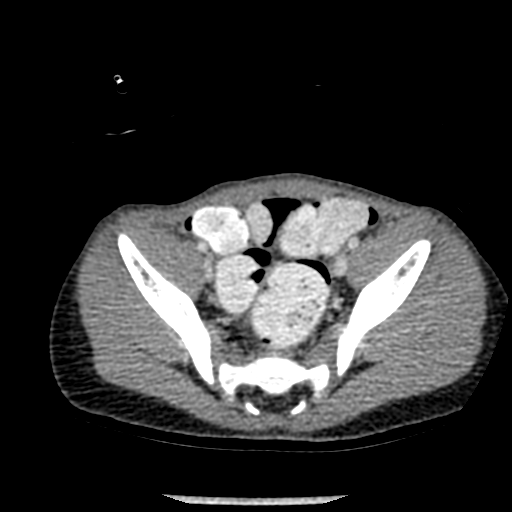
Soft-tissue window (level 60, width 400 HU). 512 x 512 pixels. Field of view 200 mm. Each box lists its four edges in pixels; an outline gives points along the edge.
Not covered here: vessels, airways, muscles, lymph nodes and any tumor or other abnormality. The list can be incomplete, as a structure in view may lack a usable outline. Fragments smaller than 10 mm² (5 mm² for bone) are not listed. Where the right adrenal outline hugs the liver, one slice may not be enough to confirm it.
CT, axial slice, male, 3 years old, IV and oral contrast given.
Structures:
[{"structure": "large intestine", "location": ["outline (264, 195) (316, 199) (344, 196) (370, 203) (380, 214) (376, 227) (352, 234) (344, 246) (328, 259) (332, 290) (327, 307) (303, 344) (282, 351) (261, 347) (241, 315) (227, 315) (220, 309) (214, 298) (215, 256) (212, 248) (204, 239) (178, 229) (183, 215) (198, 206) (240, 205)"]},
{"structure": "bones", "location": ["outline (121, 234) (130, 239) (156, 271) (192, 301) (210, 338) (212, 383) (202, 377) (183, 340) (159, 316) (138, 289) (120, 253) (118, 238)", "outline (274, 356) (287, 359) (307, 370) (325, 364) (329, 375) (327, 383) (319, 395) (314, 397) (316, 390) (313, 382) (308, 378) (293, 383) (279, 393) (271, 393) (257, 384) (241, 382) (233, 389) (233, 398) (231, 400) (227, 398) (226, 391) (219, 379) (219, 368) (223, 363) (233, 367) (244, 367) (258, 359)", "left=245, top=402, right=260, bottom=416", "left=289, top=401, right=306, bottom=417", "outline (420, 240) (429, 242) (429, 252) (415, 283) (396, 310) (364, 334) (348, 366) (339, 375) (338, 340) (343, 332) (342, 329) (349, 322) (358, 296) (363, 288)"]},
{"structure": "skin surface", "location": ["outline (282, 173) (330, 178) (433, 208) (453, 220) (476, 246) (504, 286) (508, 305) (489, 359) (463, 403) (447, 415) (424, 423) (362, 439) (316, 444) (181, 436) (93, 415) (73, 405) (61, 391) (52, 370) (50, 323) (64, 279) (97, 224) (114, 210) (127, 205) (174, 202) (226, 181)"]}]